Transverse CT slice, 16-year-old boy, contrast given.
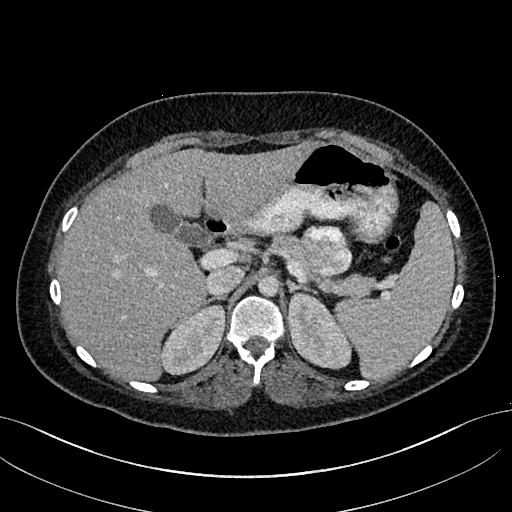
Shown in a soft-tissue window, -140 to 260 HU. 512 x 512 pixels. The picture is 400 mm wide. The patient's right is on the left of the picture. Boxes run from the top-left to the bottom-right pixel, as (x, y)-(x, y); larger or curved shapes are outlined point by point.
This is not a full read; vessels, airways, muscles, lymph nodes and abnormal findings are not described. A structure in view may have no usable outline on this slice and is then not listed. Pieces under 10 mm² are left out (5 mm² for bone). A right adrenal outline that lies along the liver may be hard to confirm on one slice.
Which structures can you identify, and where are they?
| Organ or tissue | Where |
|---|---|
| Liver | outline (309, 141) (317, 143) (286, 180) (259, 204) (236, 215) (212, 216) (203, 211) (195, 217) (185, 216) (165, 199) (155, 199) (146, 207) (144, 221) (149, 228) (188, 250) (203, 274) (206, 286) (204, 302) (163, 335) (159, 351) (161, 374) (157, 379) (139, 381) (120, 377) (88, 352) (66, 316) (60, 276) (72, 225) (102, 187) (129, 170) (180, 150) (194, 148) (248, 155) |
| Gallbladder | outline (157, 201) (168, 203) (185, 221) (190, 224) (197, 224) (212, 237) (211, 243) (207, 247) (182, 245) (156, 231) (147, 222) (146, 213) (150, 205) |
| Right kidney | outline (214, 305) (223, 309) (224, 328) (212, 356) (204, 364) (190, 372) (182, 374) (167, 372) (162, 365) (161, 356) (169, 335) (188, 316) |
| Duodenum | (203, 217)-(231, 236) |
| Stomach | outline (326, 143) (340, 144) (358, 156) (380, 164) (393, 178) (398, 194) (398, 212) (389, 235) (382, 242) (356, 240) (343, 220) (321, 221) (310, 216) (288, 233) (260, 236) (234, 232) (231, 221) (235, 217) (265, 202) (316, 146) |
| Vertebral canal | (248, 336)-(266, 353) |
| Pancreas | outline (277, 234) (296, 237) (301, 244) (307, 263) (321, 277) (327, 280) (345, 278) (354, 274) (363, 277) (374, 277) (375, 284) (373, 289) (369, 294) (360, 298) (349, 298) (320, 289) (285, 249) (278, 246) (271, 246) (271, 243) |
| Left adrenal | outline (286, 279) (299, 285) (311, 288) (315, 290) (317, 294) (302, 288) (290, 292) (290, 289) (285, 282) |
| Left kidney | outline (297, 292) (310, 294) (320, 301) (339, 324) (351, 347) (350, 360) (346, 366) (325, 368) (309, 361) (296, 350) (290, 334) (288, 314) (290, 299) |
| Small bowel | (301, 225)-(352, 276) |
| Spleen | outline (429, 201) (436, 204) (443, 215) (452, 244) (454, 277) (447, 309) (434, 336) (400, 368) (387, 377) (364, 377) (358, 351) (340, 324) (335, 307) (344, 300) (376, 300) (390, 295) (414, 248) (420, 210) |
| Large bowel | outline (393, 233) (399, 236) (401, 240) (401, 245) (398, 251) (393, 255) (390, 263) (382, 263) (379, 260) (379, 257) (386, 252) (383, 244) |
| Bone | (50, 280)-(60, 303); outline (72, 208) (75, 208) (77, 213) (69, 227) (66, 230) (63, 230) (62, 223) (64, 216); outline (78, 346) (82, 347) (91, 356) (95, 362) (94, 366) (84, 361) (78, 355) (76, 350); outline (132, 381) (149, 384) (156, 390) (153, 392) (139, 390) (131, 385) (130, 382); outline (254, 296) (265, 299) (276, 307) (282, 322) (282, 332) (273, 340) (274, 355) (261, 367) (259, 380) (256, 383) (254, 382) (254, 365) (242, 359) (236, 346) (228, 339) (234, 309) (244, 299) with a hole (252, 334) (263, 335) (272, 341) (272, 344) (266, 349) (265, 354) (257, 361) (241, 346) (241, 343); (345, 380)-(368, 389); outline (427, 346) (431, 347) (430, 353) (421, 361) (411, 365) (414, 358); (447, 211)-(459, 236); (452, 285)-(463, 307) |
| Body surface (skin) | outline (298, 90) (345, 94) (380, 104) (400, 114) (418, 126) (461, 175) (485, 223) (495, 269) (493, 321) (477, 358) (434, 389) (371, 417) (303, 431) (244, 437) (206, 437) (143, 425) (107, 409) (87, 405) (47, 379) (28, 356) (20, 338) (16, 319) (16, 284) (22, 255) (44, 197) (74, 153) (109, 122) (162, 98) (201, 92) |